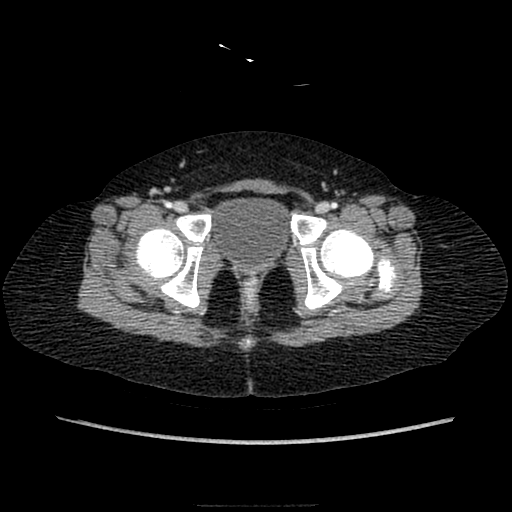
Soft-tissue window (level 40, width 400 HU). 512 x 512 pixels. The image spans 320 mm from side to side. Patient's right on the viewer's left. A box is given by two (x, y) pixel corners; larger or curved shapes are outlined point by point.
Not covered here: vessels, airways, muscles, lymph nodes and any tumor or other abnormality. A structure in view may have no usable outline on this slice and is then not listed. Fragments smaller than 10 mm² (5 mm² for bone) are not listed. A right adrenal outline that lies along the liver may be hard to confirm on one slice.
Pediatric CT, axial slice, female aged 7, IV contrast given.
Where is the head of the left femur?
Outline (342, 229) (354, 232) (361, 237) (371, 251) (371, 267) (361, 275) (354, 277) (334, 275) (326, 269) (322, 262) (320, 252) (323, 242) (332, 232); outline (383, 259) (388, 260) (394, 269) (392, 284) (387, 291) (383, 291) (380, 288) (379, 264).
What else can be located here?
- Head of the right femur: outline (158, 229) (167, 230) (174, 234) (179, 240) (183, 252) (179, 267) (172, 273) (162, 277) (152, 276) (145, 272) (136, 259) (136, 248) (141, 238) (148, 232)
- Bladder: outline (246, 198) (275, 201) (284, 208) (288, 219) (285, 249) (276, 260) (257, 269) (239, 267) (226, 258) (218, 247) (213, 231) (216, 208) (224, 202)
- Rectum: outline (248, 276) (253, 276) (256, 280) (255, 307) (251, 313) (247, 311) (243, 298) (243, 284) (244, 280)
- Remaining bones: outline (193, 246) (201, 247) (202, 249) (196, 278) (196, 289) (199, 296) (199, 303) (194, 308) (191, 308) (165, 294) (162, 291) (161, 286) (174, 278) (184, 268) (187, 259) (187, 250) (189, 247); outline (202, 214) (208, 214) (210, 216) (210, 228) (208, 234) (200, 242) (188, 239) (177, 226) (177, 220) (183, 216) (184, 217) (189, 215); outline (294, 214) (320, 218) (326, 222) (326, 226) (322, 230) (320, 235) (313, 242) (302, 245) (300, 243) (300, 240) (292, 231) (291, 228) (291, 219); outline (302, 248) (314, 248) (316, 252) (316, 262) (319, 268) (329, 278) (335, 280) (341, 286) (340, 292) (335, 297) (327, 303) (313, 309) (310, 309) (305, 304) (308, 292) (308, 283) (304, 275) (305, 264) (301, 251)
- Body surface (skin): outline (246, 130) (281, 132) (321, 142) (373, 165) (403, 190) (441, 198) (460, 208) (487, 234) (505, 265) (510, 287) (500, 308) (439, 363) (367, 385) (292, 397) (222, 398) (177, 393) (67, 365) (36, 353) (16, 338) (1, 296) (1, 283) (28, 239) (46, 218) (64, 206) (93, 197) (126, 168) (168, 148) (204, 136)